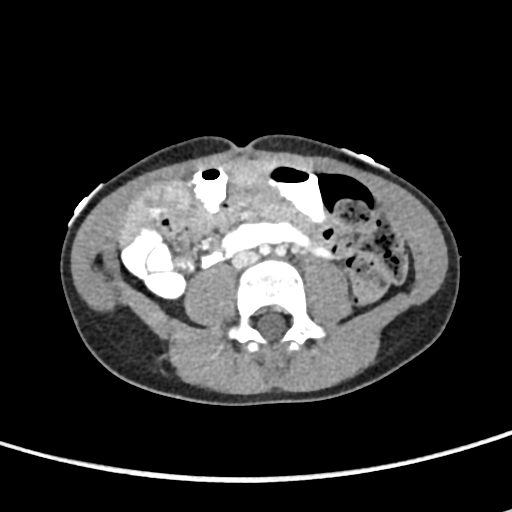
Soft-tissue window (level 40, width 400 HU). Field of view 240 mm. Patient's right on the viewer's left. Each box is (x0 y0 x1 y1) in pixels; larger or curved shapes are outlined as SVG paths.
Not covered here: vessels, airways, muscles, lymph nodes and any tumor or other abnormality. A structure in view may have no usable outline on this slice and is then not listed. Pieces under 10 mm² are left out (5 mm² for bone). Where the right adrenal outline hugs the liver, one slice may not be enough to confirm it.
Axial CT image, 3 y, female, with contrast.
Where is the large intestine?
At (154 211 197 242); outline M316 170L343 172L364 181L385 206L403 238L407 253L405 279L400 286L391 285L375 303L360 306L354 302L341 261L318 243L316 229L331 217L324 207L314 173Z.
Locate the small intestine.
Outline M239 155L290 162L311 171L328 216L315 227L316 243L337 260L314 255L296 242H262L203 269L200 260L212 249L215 238L206 236L195 243L199 238L196 221L187 211L173 209L163 211L155 218L152 229L166 243H189L195 270L185 274L187 288L181 296L166 299L155 294L141 278L128 270L121 259L117 242L125 210L154 181L189 178L197 170L223 164Z with a hole M243 207L253 209L257 213L249 220L237 225L240 210Z.
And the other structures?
- Bones: outline M269 260L284 262L297 273L303 287L305 312L324 334L321 337L306 338L297 349H290L292 340H283L294 323V317L277 304L263 305L247 318V324L265 341L257 342V349L251 351L248 348L254 341L252 339L241 342L229 335L232 329L236 330L241 325L242 317L238 309L237 294L242 275L250 267Z
- Skin surface: outline M277 134L309 138L367 156L412 184L435 204L451 230L459 256L457 295L439 336L416 357L381 379L349 393L316 401L243 406L202 404L142 389L113 374L94 357L82 340L62 286V247L78 205L102 183L146 156L178 142L205 136L246 142Z